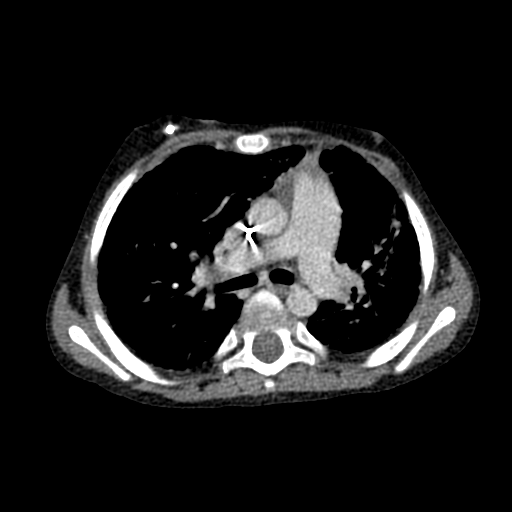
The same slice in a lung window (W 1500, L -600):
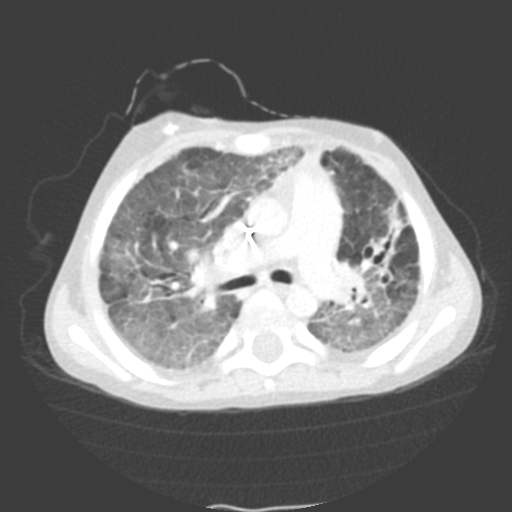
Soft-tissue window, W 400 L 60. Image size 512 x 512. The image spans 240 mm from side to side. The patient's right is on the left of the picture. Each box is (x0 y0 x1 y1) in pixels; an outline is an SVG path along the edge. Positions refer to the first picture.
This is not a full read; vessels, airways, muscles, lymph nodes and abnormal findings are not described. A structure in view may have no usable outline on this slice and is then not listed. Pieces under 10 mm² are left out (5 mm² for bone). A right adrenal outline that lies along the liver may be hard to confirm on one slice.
Axial CT image, 4-year-old boy, with intravenous and oral contrast.
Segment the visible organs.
[{"structure": "spinal canal", "location": ["(252 331 282 362)"]},
{"structure": "right lung", "location": ["outline M195 146L225 154L263 157L265 161L259 165L257 179L265 185L259 190L250 189L243 214L229 223L217 239L192 246L185 252L189 273L187 286L171 281L168 295L154 297L152 293L159 288L153 286L165 281L149 279L147 293L137 301L138 304H147L153 300L187 298L192 302L194 316L213 315L221 296H233L240 303L239 312L228 328L212 336L218 339L209 357L194 368L176 370L158 364L155 353L144 343L143 336L132 343L114 325L108 314L109 305L100 294V258L108 229L126 195L149 172L182 150Z with a hole M233 189L240 193L233 196L215 218L202 223L200 220Z with a hole M170 239L179 244L171 253L167 246Z"], "area": "45.2 cm²"},
{"structure": "left lung", "location": ["(309 322 348 341)", "outline M336 148H343L357 155L388 183L396 196L386 210L389 220L387 233L375 241L371 239V256L354 266L347 261H340L336 256L342 234L344 209L332 179L334 172L324 168L320 162L324 152Z", "outline M406 225L413 229L417 243L419 279L415 301L398 325L372 345L364 346L361 344L365 336L362 333L356 334L354 329L360 325L362 312L371 311L374 316H378L372 294L377 287L386 286L379 279L371 280L376 277L381 278L388 272V263L394 253V242Z", "(398 202 405 223)"], "area": "20.7 cm²"},
{"structure": "esophagus", "location": ["(275 285 290 298)"]},
{"structure": "bones", "location": ["outline M74 325L79 327L93 345L111 362L125 372L129 377L127 379H123L94 353L75 342L70 337L69 334V328Z", "outline M130 174L135 175L117 204L106 227L101 244L92 259V238L98 218L113 191Z", "outline M96 314H98L102 318L130 353L145 364L158 379L164 380L167 383L147 380L136 375L124 366L115 356L100 332L96 324Z", "(218 330 237 354)", "outline M280 328H285L289 331V338L294 346L313 355L314 362L312 364L302 360L293 361L274 374L268 375L262 374L247 366H234L226 372L223 370L224 362L235 356L243 349L245 345L243 336L246 332H255L252 340L251 353L258 360L267 364L277 360L284 351L281 338L275 331Z", "(236 134 267 151)", "outline M262 290L269 291L278 298L282 305L280 313L274 308L270 309L265 305H253L248 310L246 306L249 303V301L254 295Z", "(296 322 321 351)", "outline M414 323H416L414 332L401 350L383 363L372 366L367 365L368 360L378 348L396 337L407 327Z", "outline M448 306L454 310V318L449 323L434 332L425 341L413 356L410 362L403 369L397 370L396 367L429 331L439 313Z", "outline M405 194L413 201L419 210L427 226L431 238L434 261L431 276L425 289V277L422 268L420 244L416 230L409 214L404 195Z"]},
{"structure": "skin surface", "location": ["outline M167 115L242 123L323 120L371 130L387 139L413 170L475 276L479 313L465 346L436 369L391 389L249 407L187 409L147 405L116 395L65 369L56 359L46 331L48 303L58 275L90 198L122 142L139 126Z"]}]